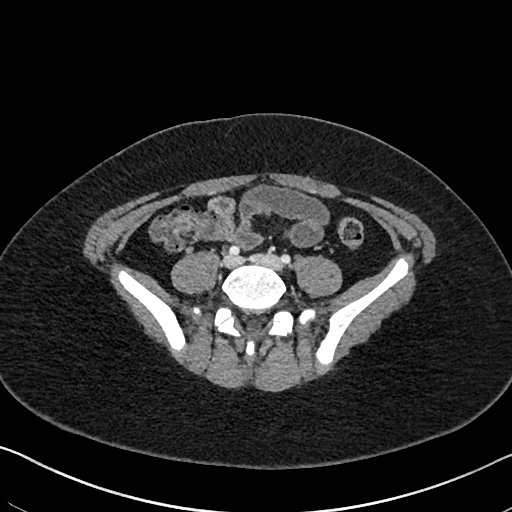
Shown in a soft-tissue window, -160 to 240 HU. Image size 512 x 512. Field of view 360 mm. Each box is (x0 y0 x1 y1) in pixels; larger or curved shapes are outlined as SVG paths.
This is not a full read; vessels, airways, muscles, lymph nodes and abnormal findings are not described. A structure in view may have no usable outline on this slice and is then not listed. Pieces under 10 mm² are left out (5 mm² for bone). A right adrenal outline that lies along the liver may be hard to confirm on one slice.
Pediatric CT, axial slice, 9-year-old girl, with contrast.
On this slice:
- Small intestine: outline M260 183L295 190L322 203L329 211V223L324 228L323 240L313 245L298 247L285 238L286 232L299 221L298 219L285 218L276 212H261L251 217L250 226L263 238V242L247 251L231 243L227 238L226 221L214 209L207 207L208 201L214 196L233 200L235 208L232 217L237 229L241 224L239 209L242 197Z
- Large intestine: (148 204 226 253); (337 216 364 249)
- Bones: outline M122 271H124L161 300L171 310L184 338V344L180 349H176L171 346L165 332L153 314L143 303L124 287L119 278L120 272Z; (215 308 239 335); (222 266 285 308); (246 342 253 354); (269 311 292 335); (300 310 314 323); outline M400 259H403L407 264L406 274L382 292L351 320L336 344L331 361L326 364L322 363L318 359L316 353L329 331L331 317L338 310L358 300L377 287L387 277Z
- Skin surface: outline M266 112L319 118L378 138L434 173L475 213L510 262V387L483 413L455 431L377 457L307 469H247L160 459L74 435L24 407L0 382L1 250L53 196L129 145L187 122Z